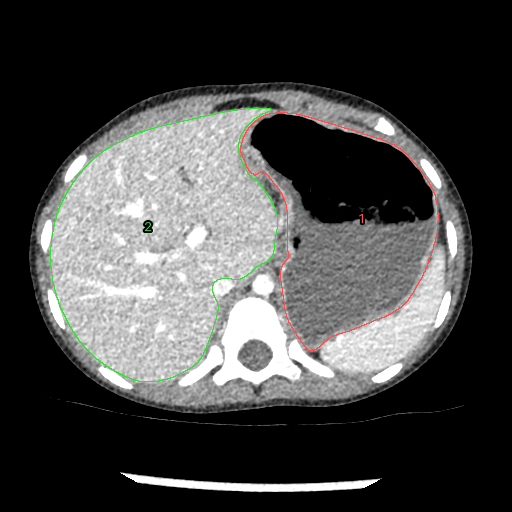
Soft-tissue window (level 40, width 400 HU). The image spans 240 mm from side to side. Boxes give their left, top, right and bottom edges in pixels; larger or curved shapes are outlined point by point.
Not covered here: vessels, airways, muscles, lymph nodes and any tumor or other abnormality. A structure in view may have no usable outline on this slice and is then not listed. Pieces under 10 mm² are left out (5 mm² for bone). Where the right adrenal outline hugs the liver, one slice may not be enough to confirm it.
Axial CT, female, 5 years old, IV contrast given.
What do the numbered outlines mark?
1: stomach
2: liver
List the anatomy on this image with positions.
| Structure | Location |
|---|---|
| Spinal canal | left=238, top=341, right=271, bottom=368 |
| Liver | outline (245, 108) (271, 109) (245, 128) (239, 139) (238, 152) (247, 172) (259, 182) (274, 206) (277, 229) (273, 254) (240, 279) (221, 278) (213, 283) (218, 310) (208, 343) (197, 363) (182, 373) (158, 381) (126, 377) (100, 362) (82, 345) (60, 308) (50, 267) (51, 237) (58, 208) (82, 169) (111, 145) (157, 126); about 94.4 cm² on this slice |
| Spleen | outline (439, 243) (445, 252) (441, 294) (431, 323) (417, 343) (395, 362) (371, 372) (349, 373) (325, 362) (320, 356) (320, 350) (327, 342) (395, 314) (411, 299); about 12.6 cm² on this slice |
| Stomach | outline (275, 112) (301, 114) (394, 144) (423, 173) (437, 203) (437, 233) (433, 249) (425, 271) (408, 300) (392, 313) (334, 335) (312, 351) (298, 338) (284, 309) (280, 281) (280, 269) (288, 257) (284, 199) (263, 171) (254, 175) (248, 170) (240, 152) (248, 127) (261, 116); about 66.6 cm² on this slice |
| Skeleton | left=40, top=220, right=52, bottom=251; left=48, top=290, right=65, bottom=328; left=64, top=155, right=86, bottom=181; left=99, top=366, right=132, bottom=388; outline (248, 297) (265, 300) (281, 317) (279, 323) (286, 335) (287, 349) (296, 340) (306, 355) (328, 367) (333, 375) (321, 376) (291, 358) (291, 362) (300, 370) (296, 379) (273, 374) (258, 383) (236, 377) (218, 385) (213, 376) (221, 369) (222, 362) (192, 384) (180, 385) (179, 381) (207, 357) (213, 345) (221, 350) (223, 357) (225, 355) (221, 342) (224, 333) (222, 330) (234, 305) with a hole (251, 338) (261, 339) (273, 352) (269, 363) (257, 372) (244, 367) (237, 359) (238, 350); left=372, top=363, right=402, bottom=382; left=375, top=118, right=394, bottom=135; left=420, top=159, right=441, bottom=188; left=433, top=292, right=450, bottom=327; left=446, top=221, right=457, bottom=256 |
| Outer skin contour | outline (262, 82) (311, 84) (363, 98) (394, 116) (432, 152) (459, 194) (471, 234) (469, 282) (457, 319) (438, 349) (408, 376) (378, 393) (342, 405) (280, 406) (192, 414) (155, 409) (126, 399) (82, 372) (56, 343) (42, 317) (29, 261) (31, 228) (40, 199) (64, 160) (90, 135) (134, 104) (181, 88) |